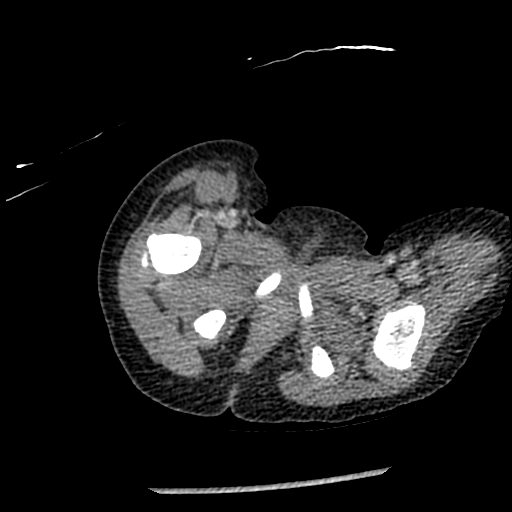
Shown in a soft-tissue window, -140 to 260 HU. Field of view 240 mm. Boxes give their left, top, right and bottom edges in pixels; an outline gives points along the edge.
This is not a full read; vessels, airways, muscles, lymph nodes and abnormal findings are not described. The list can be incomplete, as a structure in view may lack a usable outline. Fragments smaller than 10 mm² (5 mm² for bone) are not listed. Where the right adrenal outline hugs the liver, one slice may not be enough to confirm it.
Axial CT, 2 y, girl, with intravenous and oral contrast.
Outlined structures:
| Label | Position |
|---|---|
| Right proximal femur | left=139, top=232, right=202, bottom=276 |
| Left proximal femur | outline (409, 304) (421, 304) (424, 307) (424, 321) (411, 366) (406, 371) (398, 371) (378, 360) (372, 352) (372, 347) (383, 316) (389, 310) |
| Other bones | left=194, top=309, right=225, bottom=338; left=256, top=273, right=280, bottom=295; left=299, top=285, right=312, bottom=317; left=311, top=346, right=333, bottom=377 |
| Skin surface | outline (216, 139) (242, 142) (254, 152) (268, 200) (268, 205) (258, 213) (262, 222) (268, 223) (282, 208) (302, 205) (328, 208) (350, 218) (363, 230) (368, 237) (364, 246) (373, 255) (381, 250) (383, 240) (400, 226) (441, 210) (484, 207) (510, 219) (510, 290) (460, 369) (444, 386) (418, 401) (343, 422) (255, 423) (227, 415) (197, 416) (176, 411) (154, 401) (133, 383) (112, 345) (98, 294) (97, 271) (104, 237) (122, 202) (152, 168) (180, 150) |